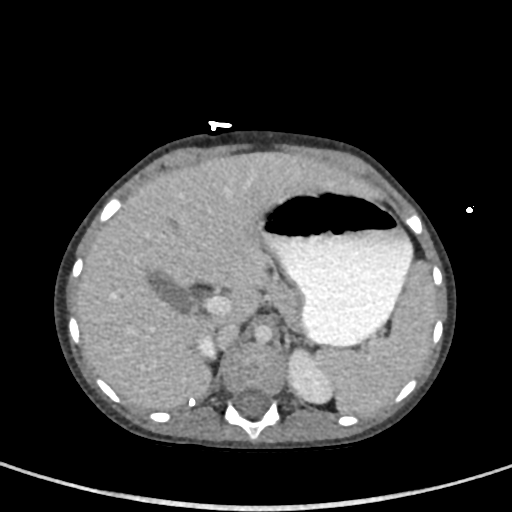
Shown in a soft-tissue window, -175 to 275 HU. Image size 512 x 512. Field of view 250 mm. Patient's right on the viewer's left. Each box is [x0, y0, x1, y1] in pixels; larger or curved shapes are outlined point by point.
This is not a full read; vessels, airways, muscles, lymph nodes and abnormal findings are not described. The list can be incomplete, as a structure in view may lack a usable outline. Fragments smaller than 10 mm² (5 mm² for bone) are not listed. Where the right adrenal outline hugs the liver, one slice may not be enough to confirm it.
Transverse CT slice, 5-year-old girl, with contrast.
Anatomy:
Spinal canal: [236, 385, 269, 417]
Liver: outline 258,152 300,155 329,164 365,181 379,190 384,198 376,200 362,193 343,190 310,189 285,193 273,199 262,210 256,224 267,261 267,285 261,291 257,309 239,325 229,321 233,300 227,287 196,283 186,289 163,270 149,273 145,281 150,290 180,313 205,314 222,318 225,322 212,334 199,329 192,337 193,349 211,369 211,381 200,403 180,409 155,410 128,401 96,370 81,334 79,285 95,240 127,201 162,175 197,162
Gallbladder: outline 155,272 161,272 167,275 188,294 190,299 190,308 187,311 180,311 160,297 151,288 147,281 147,278
Spleen: outline 418,259 427,262 435,296 431,338 420,366 384,404 359,412 341,412 336,404 336,387 314,362 315,353 328,348 358,350 369,340 388,336 411,265
Stomach: outline 312,191 351,193 377,202 395,216 412,247 411,262 389,319 374,335 355,345 320,343 305,333 300,320 300,295 286,280 261,239 259,219 269,205 290,194
Pancreas: outline 271,276 277,277 295,296 299,307 299,316 295,323 292,323 274,303 268,290 268,283
Duodenum: [193, 331, 217, 360]
Left adrenal gland: [279, 326, 299, 348]
Left kidney: [287, 347, 334, 403]
Bones: [70, 320, 78, 339]; [74, 261, 81, 274]; [99, 381, 117, 400]; [101, 200, 119, 219]; [152, 412, 168, 421]; outline 272,406 274,406 277,411 277,419 272,424 264,427 254,437 251,436 241,426 231,423 226,418 226,411 228,408 231,407 245,420 250,422 257,422 264,416; [340, 416, 355, 425]; [398, 382, 414, 399]; [407, 216, 421, 232]; [434, 269, 441, 283]; [434, 323, 441, 340]
Skin surface: outline 247,129 321,136 362,150 380,163 422,209 449,260 455,284 455,323 443,364 428,390 409,412 388,428 359,443 233,448 154,441 131,433 104,414 83,391 62,352 54,318 56,279 68,244 95,203 130,168 164,144 207,132 215,136